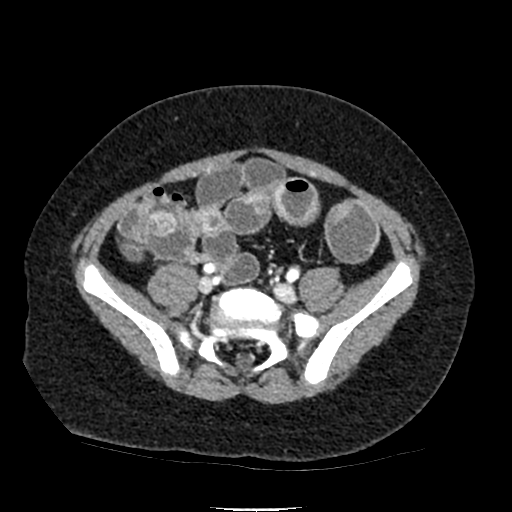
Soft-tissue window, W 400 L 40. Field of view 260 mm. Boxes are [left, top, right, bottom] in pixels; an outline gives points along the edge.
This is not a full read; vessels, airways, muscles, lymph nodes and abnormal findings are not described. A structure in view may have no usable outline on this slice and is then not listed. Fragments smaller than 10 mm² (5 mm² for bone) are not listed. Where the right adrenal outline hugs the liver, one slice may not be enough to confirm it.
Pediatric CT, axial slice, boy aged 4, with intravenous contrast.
On this slice:
[{"structure": "large intestine", "location": ["[115, 203, 143, 263]", "outline 292,177 306,180 317,193 320,210 311,222 304,225 293,225 273,212 259,229 250,233 238,234 227,226 225,211 232,199 253,190 271,188", "outline 348,198 356,198 364,203 375,216 379,226 379,240 372,253 363,261 351,263 340,260 333,253 324,234 324,223 329,210 338,202"], "area": "about 19.7 cm² on this slice"},
{"structure": "small intestine", "location": ["outline 250,157 270,160 286,172 283,179 272,185 243,188 220,210 224,225 235,236 237,248 258,260 259,273 254,279 226,285 211,261 196,264 166,260 146,249 139,225 144,210 142,200 150,186 158,184 169,194 181,193 187,208 196,210 195,183 203,172 229,162 241,163"], "area": "about 24.2 cm² on this slice"},
{"structure": "skeleton", "location": ["outline 90,265 97,269 104,281 122,301 162,328 171,343 178,364 178,369 174,374 167,373 160,367 155,348 149,338 134,321 106,301 85,290 83,286 84,272", "[180, 332, 190, 347]", "outline 217,328 234,331 231,333 227,333 224,336 217,336 217,339 213,342 212,346 214,355 221,364 206,359 199,352 200,346 204,338 213,336 213,331", "[219, 288, 280, 322]", "outline 258,327 265,330 273,330 275,332 278,339 285,346 286,356 283,359 263,369 255,370 256,367 261,365 270,356 272,352 270,345 267,342 263,342 255,337 240,334 240,329", "[294, 313, 318, 337]", "outline 400,262 403,262 409,268 412,279 411,283 360,321 339,345 330,362 326,376 317,383 310,383 304,375 306,366 325,335 333,326 349,319 362,309 381,289"]},
{"structure": "outer skin contour", "location": ["outline 238,84 308,88 345,100 379,119 411,148 432,174 453,206 469,243 475,275 473,300 461,343 445,378 412,420 383,441 358,453 311,463 280,463 150,451 96,441 74,432 58,417 26,366 24,255 32,228 60,182 107,132 145,106 192,90"]}]